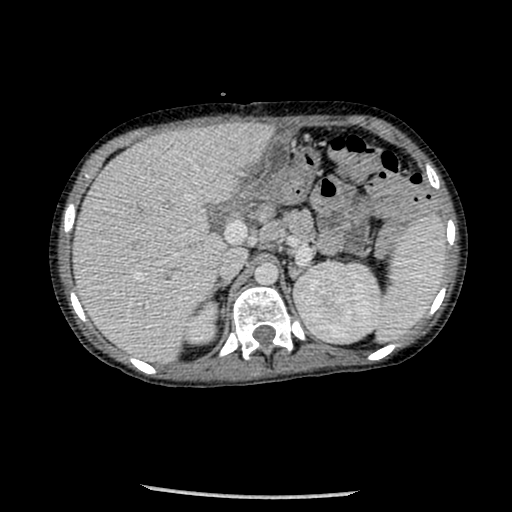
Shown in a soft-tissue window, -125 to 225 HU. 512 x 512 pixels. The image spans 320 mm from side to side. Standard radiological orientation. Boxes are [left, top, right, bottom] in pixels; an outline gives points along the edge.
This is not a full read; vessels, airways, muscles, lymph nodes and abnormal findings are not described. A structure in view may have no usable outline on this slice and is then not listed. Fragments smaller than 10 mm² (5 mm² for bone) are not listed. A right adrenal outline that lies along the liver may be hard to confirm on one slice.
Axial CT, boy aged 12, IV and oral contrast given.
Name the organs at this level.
Liver, right kidney, small intestine, right adrenal gland, spinal canal, stomach, pancreas, left kidney, large intestine and spleen.
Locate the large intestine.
At [326, 130, 380, 184]; outline 416,171 421,172 427,180 437,209 431,209 409,221 397,234 387,255 383,259 378,259 375,257 373,249 378,231 383,224 374,207 373,196 379,190.
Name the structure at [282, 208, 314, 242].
Pancreas.
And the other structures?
- Liver: outline 223,123 266,123 273,125 274,131 263,153 241,167 234,192 224,200 210,201 205,206 209,230 226,243 217,262 218,276 186,319 177,356 170,362 149,361 112,343 92,321 82,302 72,264 80,211 99,173 133,145 172,130
- Right kidney: [185, 299, 219, 345]
- Small intestine: outline 281,125 298,125 300,127 289,144 289,158 286,165 275,172 266,182 259,194 257,204 247,216 231,217 225,224 223,231 217,233 210,225 207,207 225,203 235,196 241,185 245,167 266,155 267,148 274,139 276,130; outline 385,148 391,148 399,155 401,177 378,187 369,196 376,219 371,224 364,253 360,256 343,252 322,255 315,246 318,226 308,201 310,193 326,174 333,174 356,187 363,185 382,170 382,151
- Right adrenal gland: [213, 280, 228, 289]; [220, 291, 225, 326]
- Spinal canal: [252, 324, 275, 344]
- Stomach: outline 304,146 311,146 318,150 320,162 303,200 298,204 286,204 265,197 263,192 267,185 289,164
- Left kidney: outline 326,261 359,263 369,269 377,283 381,296 377,325 361,339 345,343 324,341 309,330 300,316 293,296 294,283 310,266
- Spleen: outline 432,211 441,220 445,238 444,264 437,292 425,313 411,328 390,341 380,342 376,333 382,314 383,296 388,288 393,246 407,225
- Bones: [64, 205, 74, 231]; [71, 293, 84, 319]; [131, 358, 154, 373]; outline 250,288 270,288 274,290 289,317 289,325 291,326 296,321 299,324 303,332 303,338 290,330 291,349 275,344 273,342 276,333 275,328 267,323 261,323 252,332 252,337 259,344 248,354 247,358 243,355 243,345 239,340 232,351 221,355 221,350 230,334 232,333 236,338 238,337 233,316 234,304 241,294; [369, 345, 394, 359]; [427, 166, 439, 188]; [430, 289, 444, 313]; [447, 220, 455, 243]
- Skin surface: outline 280,100 340,100 382,109 403,121 440,161 459,196 467,230 465,274 445,324 419,351 394,365 251,385 157,385 132,377 97,358 80,342 64,317 52,286 48,260 54,212 77,164 110,130 142,114 208,102